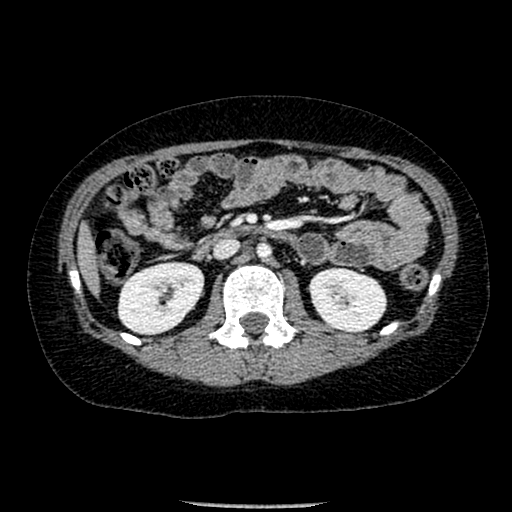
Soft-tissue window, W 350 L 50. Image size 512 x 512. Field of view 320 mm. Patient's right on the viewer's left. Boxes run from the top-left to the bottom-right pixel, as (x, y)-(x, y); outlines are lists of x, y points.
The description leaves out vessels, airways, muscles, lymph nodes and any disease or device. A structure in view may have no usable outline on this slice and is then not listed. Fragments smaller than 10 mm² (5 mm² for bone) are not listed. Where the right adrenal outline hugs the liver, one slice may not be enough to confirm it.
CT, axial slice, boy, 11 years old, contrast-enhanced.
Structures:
Spinal canal at (241, 313)-(267, 333). The liver is at outline (84, 218) (87, 220) (88, 223) (98, 271) (99, 287) (97, 297) (90, 291) (86, 285) (80, 272) (76, 256) (77, 235) (80, 224). The duodenum is at outline (237, 226) (261, 226) (271, 228) (290, 234) (295, 239) (293, 243) (288, 243) (280, 239) (263, 234) (237, 235) (217, 240) (214, 243) (211, 250) (205, 256) (200, 259) (194, 258) (194, 250) (202, 240) (213, 234). Small intestine at outline (215, 153) (228, 153) (239, 159) (280, 154) (299, 156) (309, 162) (332, 159) (357, 169) (376, 165) (387, 172) (402, 175) (406, 188) (422, 200) (432, 215) (427, 248) (421, 255) (387, 270) (370, 265) (343, 265) (329, 260) (310, 265) (300, 258) (295, 249) (302, 234) (318, 233) (330, 243) (338, 228) (352, 222) (393, 225) (386, 207) (374, 193) (363, 192) (357, 206) (346, 211) (336, 205) (340, 197) (328, 189) (287, 182) (270, 199) (222, 208) (220, 204) (233, 190) (233, 184) (229, 179) (212, 173) (205, 173) (194, 185) (194, 197) (178, 215) (179, 232) (193, 242) (190, 247) (177, 251) (162, 249) (123, 224) (120, 212) (124, 208) (138, 208) (145, 212) (151, 196) (172, 181) (191, 158); (200, 215)-(216, 229). Large intestine: (95, 227)-(140, 284); outline (164, 158) (174, 158) (180, 162) (179, 170) (175, 175) (163, 180) (150, 193) (138, 197) (132, 202) (118, 208) (106, 208) (104, 193) (106, 187) (111, 182) (137, 166); (398, 263)-(428, 291). Right kidney at outline (165, 262) (184, 262) (196, 266) (203, 275) (201, 291) (183, 318) (170, 329) (150, 335) (137, 333) (124, 326) (118, 317) (117, 305) (122, 287) (133, 274). The left kidney is at outline (332, 268) (358, 272) (372, 278) (382, 288) (386, 306) (379, 320) (369, 329) (359, 332) (343, 330) (323, 320) (317, 312) (310, 295) (310, 281) (317, 273). The skeleton is at (70, 270)-(79, 288); (121, 333)-(139, 344); outline (245, 266) (260, 266) (269, 270) (283, 287) (282, 315) (295, 330) (288, 341) (277, 347) (264, 341) (269, 317) (260, 311) (248, 311) (238, 320) (243, 329) (241, 335) (247, 340) (244, 347) (232, 348) (210, 336) (226, 320) (225, 284) (233, 272); (381, 323)-(396, 333); (430, 274)-(439, 294). Outer skin contour at outline (252, 94) (307, 96) (377, 114) (414, 134) (454, 170) (479, 212) (489, 267) (487, 314) (471, 356) (454, 377) (428, 395) (406, 403) (370, 409) (323, 413) (234, 413) (183, 419) (88, 403) (74, 394) (50, 367) (30, 313) (26, 288) (28, 254) (36, 223) (47, 199) (84, 156) (122, 128) (179, 106).